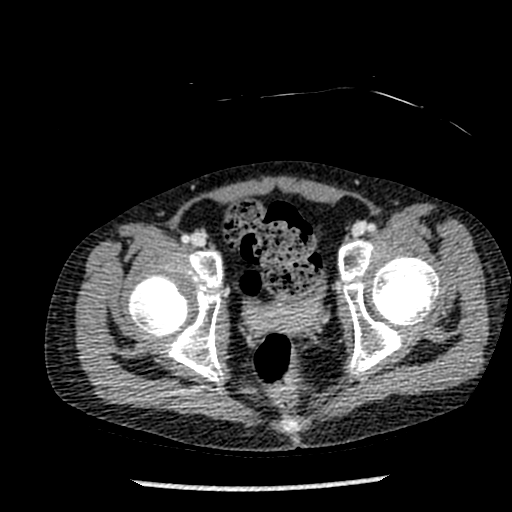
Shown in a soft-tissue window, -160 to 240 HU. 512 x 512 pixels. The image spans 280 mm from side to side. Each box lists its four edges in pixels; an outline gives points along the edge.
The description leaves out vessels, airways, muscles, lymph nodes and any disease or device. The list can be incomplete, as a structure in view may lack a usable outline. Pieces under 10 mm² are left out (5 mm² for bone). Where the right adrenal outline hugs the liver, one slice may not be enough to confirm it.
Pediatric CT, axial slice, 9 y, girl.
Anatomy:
Large intestine at outline (241, 198) (254, 198) (264, 206) (273, 199) (287, 200) (310, 222) (324, 260) (324, 274) (315, 288) (294, 300) (276, 298) (269, 302) (247, 298) (238, 291) (238, 274) (253, 266) (227, 248) (222, 235) (222, 219) (229, 204). Urinary bladder at left=275, top=300, right=284, bottom=310. Rectum at outline (272, 330) (289, 335) (294, 345) (299, 396) (296, 404) (289, 408) (278, 408) (274, 405) (258, 378) (252, 362) (252, 354) (256, 345) (267, 332). Uterus and cervix: outline (319, 288) (323, 288) (324, 290) (323, 308) (321, 318) (313, 329) (296, 333) (272, 328) (260, 335) (253, 335) (246, 328) (242, 313) (242, 304) (244, 301) (248, 300) (260, 304) (268, 304) (276, 311) (281, 312) (287, 304) (300, 300). Right femoral head at outline (151, 277) (167, 279) (186, 304) (186, 314) (183, 321) (177, 328) (166, 334) (148, 332) (134, 320) (130, 311) (129, 303) (133, 291) (140, 283). Left femoral head at outline (401, 258) (416, 259) (426, 263) (435, 272) (438, 281) (437, 293) (428, 310) (421, 319) (411, 324) (400, 324) (386, 318) (378, 309) (373, 298) (373, 284) (378, 272) (389, 262). Other bones: outline (199, 291) (208, 296) (219, 295) (220, 301) (214, 329) (216, 357) (223, 373) (223, 379) (219, 384) (205, 380) (205, 377) (202, 377) (198, 372) (177, 361) (169, 354) (172, 347) (171, 344) (197, 319) (199, 313) (197, 295); outline (208, 251) (215, 252) (220, 259) (222, 275) (220, 283) (216, 287) (208, 287) (206, 284) (207, 282) (199, 276) (199, 274) (190, 262) (190, 256) (192, 254) (195, 254) (197, 252); outline (356, 241) (365, 242) (372, 246) (369, 262) (361, 275) (356, 275) (349, 281) (343, 280) (339, 268) (339, 251) (343, 246); outline (353, 283) (361, 283) (363, 285) (362, 298) (367, 314) (375, 322) (382, 322) (394, 330) (400, 337) (400, 346) (397, 349) (372, 365) (365, 373) (357, 376) (352, 374) (347, 367) (354, 352) (355, 331) (349, 304) (345, 297) (344, 286); left=422, top=300, right=437, bottom=321. The outer skin contour is at outline (278, 160) (321, 163) (404, 184) (459, 206) (489, 231) (510, 266) (510, 298) (489, 359) (464, 402) (434, 419) (361, 441) (276, 453) (222, 451) (177, 443) (101, 421) (65, 402) (52, 387) (47, 374) (44, 338) (54, 287) (77, 245) (132, 206) (179, 184) (233, 166).